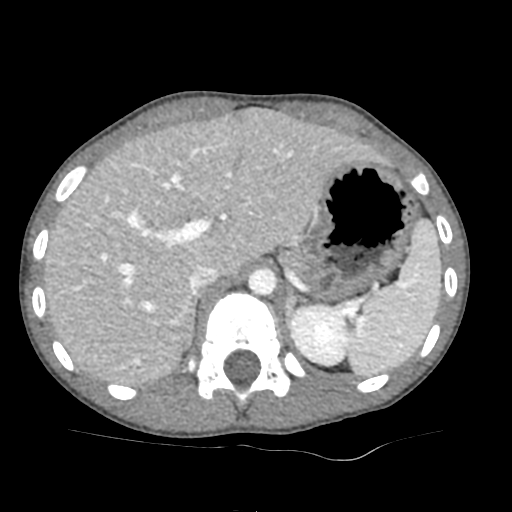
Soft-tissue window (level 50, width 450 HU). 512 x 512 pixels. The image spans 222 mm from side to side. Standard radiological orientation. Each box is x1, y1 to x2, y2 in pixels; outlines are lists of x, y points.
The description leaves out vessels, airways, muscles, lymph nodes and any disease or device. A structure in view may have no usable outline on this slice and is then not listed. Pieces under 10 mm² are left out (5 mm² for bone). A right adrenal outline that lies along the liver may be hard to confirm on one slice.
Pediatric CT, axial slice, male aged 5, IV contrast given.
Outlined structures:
Spinal canal: x1=224 y1=350 x2=260 y2=385
Liver: outline [245, 108, 274, 110, 332, 128, 373, 148, 394, 166, 367, 160, 338, 165, 321, 184, 310, 221, 299, 235, 237, 271, 231, 272, 207, 263, 195, 267, 186, 280, 192, 297, 179, 359, 163, 378, 151, 383, 126, 385, 90, 375, 76, 363, 58, 336, 47, 304, 46, 260, 62, 210, 96, 164, 120, 145, 155, 130, 210, 120]
Spleen: outline [422, 217, 433, 224, 440, 251, 441, 286, 432, 325, 420, 347, 401, 365, 380, 373, 359, 375, 349, 361, 350, 332, 354, 329, 357, 337, 362, 334, 366, 321, 364, 304, 379, 290, 398, 280, 410, 253, 412, 230]
Stomach: outline [353, 162, 371, 162, 392, 169, 416, 197, 419, 215, 392, 273, 375, 279, 359, 293, 318, 302, 312, 296, 302, 242, 313, 230, 324, 182, 335, 169]
Pancreas: x1=278 y1=250 x2=308 y2=281
Right adrenal gland: x1=183 y1=297 x2=197 y2=351
Left adrenal gland: x1=285 y1=285 x2=308 y2=325
Left kidney: outline [315, 303, 336, 309, 345, 324, 347, 352, 343, 360, 333, 366, 323, 366, 306, 358, 297, 348, 290, 332, 294, 311, 300, 306]
Bones: x1=32 y1=287 x2=46 y2=316; x1=33 y1=230 x2=48 y2=259; x1=53 y1=341 x2=73 y2=370; outline [81, 166, 85, 168, 85, 172, 80, 182, 64, 200, 59, 201, 56, 198, 56, 192, 60, 183, 68, 173]; x1=108 y1=384 x2=135 y2=400; x1=189 y1=360 x2=194 y2=370; outline [232, 293, 241, 293, 264, 303, 274, 319, 276, 338, 280, 344, 277, 358, 289, 379, 289, 387, 282, 396, 264, 389, 251, 391, 240, 399, 237, 393, 247, 392, 261, 369, 257, 355, 243, 348, 231, 351, 223, 361, 224, 373, 234, 388, 216, 388, 209, 399, 199, 394, 197, 371, 203, 357, 202, 344, 206, 339, 207, 321, 216, 303]; x1=284 y1=353 x2=304 y2=376; x1=357 y1=374 x2=388 y2=392; x1=411 y1=173 x2=428 y2=194; x1=420 y1=325 x2=439 y2=356; x1=436 y1=216 x2=452 y2=243; x1=444 y1=268 x2=457 y2=296
Skin surface: outline [187, 91, 311, 93, 340, 98, 378, 119, 435, 171, 455, 205, 465, 232, 469, 255, 468, 292, 459, 326, 446, 352, 431, 372, 399, 400, 375, 411, 285, 435, 167, 438, 129, 429, 104, 417, 65, 389, 42, 363, 28, 336, 19, 299, 22, 243, 42, 192, 64, 161, 94, 135, 148, 102]